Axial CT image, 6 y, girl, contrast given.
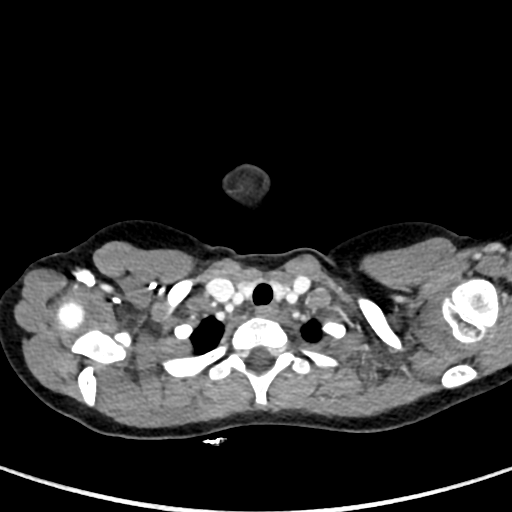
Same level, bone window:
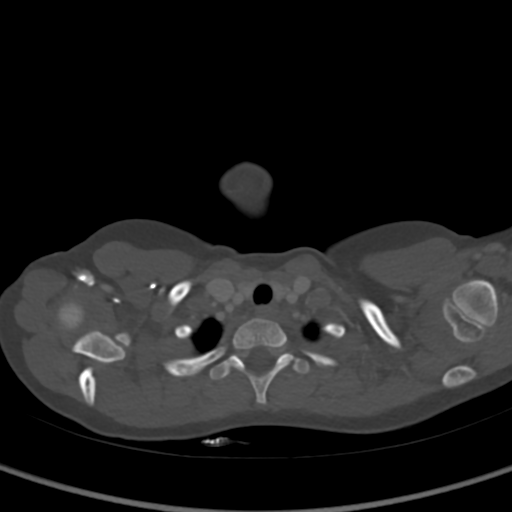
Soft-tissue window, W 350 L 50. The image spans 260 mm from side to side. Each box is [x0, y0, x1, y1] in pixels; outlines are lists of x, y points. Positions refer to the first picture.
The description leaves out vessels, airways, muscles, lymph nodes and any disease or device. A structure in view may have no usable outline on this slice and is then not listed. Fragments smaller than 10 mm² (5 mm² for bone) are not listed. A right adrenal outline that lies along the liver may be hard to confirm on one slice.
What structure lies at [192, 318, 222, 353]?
Right lung.
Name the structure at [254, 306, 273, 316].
Esophagus.
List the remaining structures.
- Vertebral canal: [245, 347, 273, 371]
- Left lung: [303, 322, 319, 339]
- Bone: [59, 303, 82, 328]; [72, 330, 125, 363]; [78, 367, 96, 405]; [115, 333, 130, 346]; outline 222,346 225,348 223,354 193,375 172,375 164,365 166,362 170,360 201,356; outline 184,280 189,280 191,282 190,289 186,295 171,309 171,306 168,302 168,294 177,283; [174, 324, 191, 339]; outline 286,352 290,353 295,358 299,358 303,362 306,362 309,366 309,370 305,373 296,371 293,368 294,361 292,360 281,369 269,383 265,391 266,402 264,404 258,403 256,401 256,393 254,388 248,376 244,372 231,367 229,369 229,373 222,378 213,379 210,377 210,370 233,354 236,354 243,362 246,372 259,377 271,370 275,365 278,356; [232, 318, 287, 349]; [304, 351, 335, 366]; [323, 322, 345, 338]; outline 361,299 370,301 380,309 389,328 399,340 399,348 391,346 376,333 360,307 359,301; [442, 365, 475, 386]; outline 471,280 484,280 493,286 497,297 498,309 495,321 492,325 484,327 484,331 479,339 464,342 453,335 452,328 444,317 443,306 446,299 452,301 452,293 456,288
- Body surface (skin): outline 127,220 160,222 207,242 251,253 329,248 365,230 398,222 427,222 470,236 510,229 510,383 412,425 374,433 284,425 244,426 208,437 158,441 129,440 96,433 41,401 1,355 0,296 1,290 33,262 68,249 106,226; [227, 166, 267, 205]